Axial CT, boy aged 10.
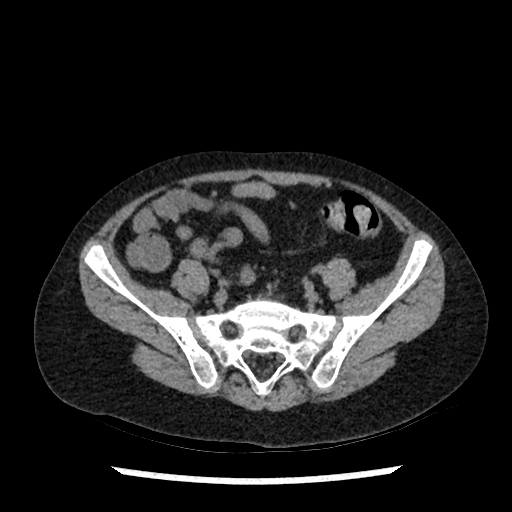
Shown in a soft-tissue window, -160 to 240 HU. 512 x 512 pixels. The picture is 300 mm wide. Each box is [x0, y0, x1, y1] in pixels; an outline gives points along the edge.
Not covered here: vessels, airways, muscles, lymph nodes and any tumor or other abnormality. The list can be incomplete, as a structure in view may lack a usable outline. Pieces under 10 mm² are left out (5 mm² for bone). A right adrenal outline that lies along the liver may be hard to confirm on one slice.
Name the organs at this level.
Large intestine, small intestine and urinary bladder.
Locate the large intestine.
At [125, 232, 171, 272]; [320, 189, 382, 238].
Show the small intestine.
Outline 171,188 187,190 204,198 215,200 217,204 212,209 206,211 190,209 181,212 179,214 179,219 175,222 170,219 164,219 154,213 160,229 151,228 138,233 134,231 131,225 131,220 134,215 140,209 147,206; [175, 224, 192, 239]; outline 226,228 239,229 242,233 242,241 240,244 235,246 223,247 218,252 218,255 221,259 220,262 211,263 204,258 195,258 191,255 189,251 189,246 193,239 202,238 207,245 210,245 214,241 218,233; outline 223,202 233,202 240,204 255,213 265,225 269,234 269,241 267,243 263,243 257,239 235,214 228,211 223,214 220,214 217,211 217,208; [238, 262, 256, 285].
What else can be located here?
Urinary bladder: [231, 182, 275, 198]
Bones: outline 98,245 102,248 122,285 149,310 159,316 185,318 197,344 209,355 212,361 217,375 212,385 205,387 199,383 182,348 157,320 110,286 89,266 85,258 90,249; outline 256,301 274,302 302,313 332,316 335,319 327,338 321,342 307,369 304,371 295,366 286,371 266,386 268,391 264,394 257,392 254,381 242,369 232,363 225,364 228,360 226,351 220,345 210,345 196,321 198,317 226,314 240,305 with a hole 226,318 240,323 244,328 239,339 227,341 220,336 218,325 with a hole 295,323 306,327 307,339 298,344 290,344 280,332 with a hole 248,348 255,351 276,350 286,359 266,382 260,383 241,358 241,353; outline 419,240 424,240 431,248 418,276 355,340 344,356 334,380 327,387 319,387 312,376 322,358 332,348 334,340 341,331 343,327 342,319 346,316 369,315 379,307 398,283 410,258 414,244
Skin surface: outline 210,150 296,150 328,154 378,173 429,208 464,250 479,278 487,303 488,326 483,351 463,383 433,408 380,435 285,449 172,437 87,413 61,400 48,386 38,366 34,348 34,315 42,285 68,236 84,214 123,180 168,158